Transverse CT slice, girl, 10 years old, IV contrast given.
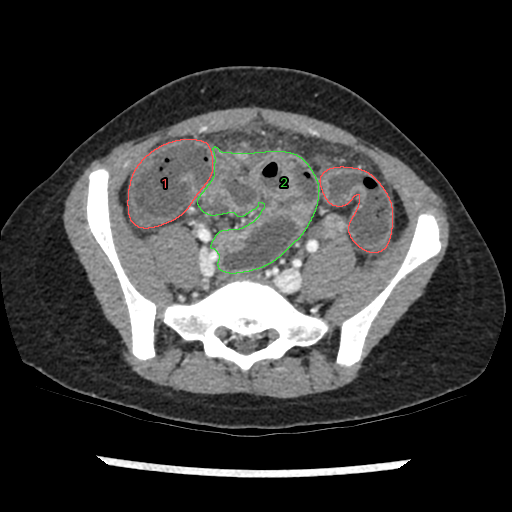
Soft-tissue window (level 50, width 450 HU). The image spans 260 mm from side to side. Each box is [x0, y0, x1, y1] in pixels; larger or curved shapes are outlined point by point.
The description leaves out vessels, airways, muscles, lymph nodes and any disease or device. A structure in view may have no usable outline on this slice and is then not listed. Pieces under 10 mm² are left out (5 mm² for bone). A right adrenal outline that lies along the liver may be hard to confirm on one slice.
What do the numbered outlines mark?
1: large bowel
2: small bowel
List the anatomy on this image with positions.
Small bowel at outline 214,146 222,152 232,153 290,152 308,164 317,180 317,205 307,227 279,257 262,267 236,273 218,268 219,255 210,247 215,235 221,230 238,229 252,222 264,204 259,202 255,209 243,216 233,212 210,215 200,209 197,199 214,175. Large bowel: outline 180,139 196,139 208,144 212,155 211,175 181,215 158,226 138,227 128,214 128,189 132,174 151,151; outline 340,166 368,172 380,183 389,197 392,207 392,228 389,241 381,251 369,252 362,249 352,240 348,232 349,222 358,206 359,195 355,195 345,205 336,206 329,203 322,192 319,181 322,173 329,168. The bone is at outline 98,169 104,169 108,173 107,197 110,229 120,265 134,288 156,306 153,322 154,355 145,360 139,359 132,352 131,323 120,281 112,263 88,225 86,206 89,175; outline 236,281 269,286 300,313 321,320 327,326 326,331 309,345 293,345 280,357 258,360 244,370 223,357 208,356 201,340 185,339 164,321 164,313 169,306 195,304 with a hole 222,325 248,335 274,328 280,335 267,347 243,355 226,347 214,335 214,330; outline 422,214 430,214 436,221 441,244 439,251 408,272 392,288 370,324 360,358 349,366 338,363 337,356 340,348 342,324 371,303 398,272 410,247 418,217. Body surface (skin): outline 225,66 290,68 344,86 391,121 446,178 491,253 505,297 503,317 493,349 485,366 472,381 431,401 368,419 287,429 223,429 172,421 76,393 52,381 25,360 1,300 1,224 79,145 127,107 180,77.